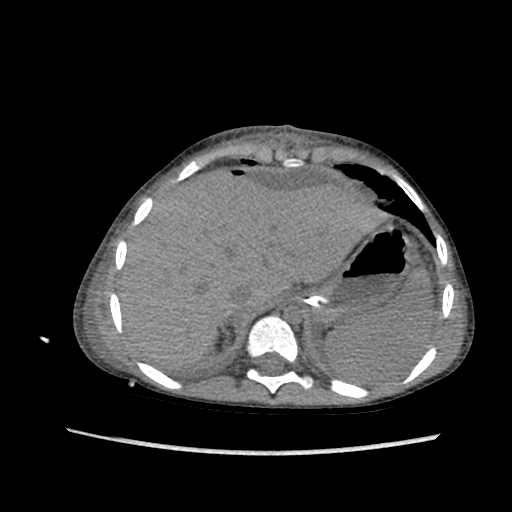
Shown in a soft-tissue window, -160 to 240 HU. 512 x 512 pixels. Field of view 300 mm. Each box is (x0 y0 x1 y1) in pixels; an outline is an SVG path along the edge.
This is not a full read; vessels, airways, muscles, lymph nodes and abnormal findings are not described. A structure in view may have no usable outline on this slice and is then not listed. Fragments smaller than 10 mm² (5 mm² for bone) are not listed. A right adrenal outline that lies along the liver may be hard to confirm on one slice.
Transverse CT slice, 8-year-old girl.
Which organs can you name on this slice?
Liver, right adrenal gland, spinal canal, esophagus, stomach, spleen and left lung.
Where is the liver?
Outline M213 171H223L237 180L273 191L331 184L387 217L360 237L327 276L285 289L267 301L233 315L223 325L198 366L181 375H171L141 356L128 339L120 305L123 271L132 238L159 201L180 184Z.
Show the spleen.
Outline M418 266L427 269L435 300L434 327L424 351L402 378L387 385L365 386L345 379L335 371L326 356L324 338L327 332L391 302Z.
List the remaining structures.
Right adrenal gland: (221 330 233 347)
Spinal canal: (257 353 284 375)
Esophagus: (291 289 314 305)
Stomach: outline M394 224L410 235L415 250L413 268L397 293L383 305L356 313L332 325L320 322L312 312L316 289L328 281L369 234Z
Left lung: outline M346 164L350 166L357 165L370 168L382 177L388 178L394 182L422 214L429 227L432 239L430 240L423 231L411 221L389 210V206L395 201L392 197L390 199L382 197L362 179L347 175L341 169V166Z
Skeleton: (110 294 121 331); (116 242 126 268); (134 199 151 223); outline M139 364H146L161 372L165 376L177 383L179 387L170 388L157 382L145 374L141 370Z; (179 162 198 179); outline M251 370L255 371L261 377L283 376L290 372H293L301 379L305 377L310 378L311 384L308 387H305L296 381L284 382L280 384L272 392L265 384L248 377L247 374Z; (249 317 296 360); (332 380 366 397); outline M398 179L403 181L414 191L422 205V208H420L412 200L399 184Z; outline M433 348L435 350V354L429 365L415 377L405 382L413 369L426 353Z; (437 236 447 263); (442 285 453 316)
Outer skin contour: outline M263 124L297 126L360 140L396 162L427 199L453 241L475 316L473 338L467 354L446 377L394 401L369 407L314 411L250 409L186 401L155 393L138 383L107 373L82 350L72 320L76 294L94 253L124 205L145 182L199 140L232 128Z